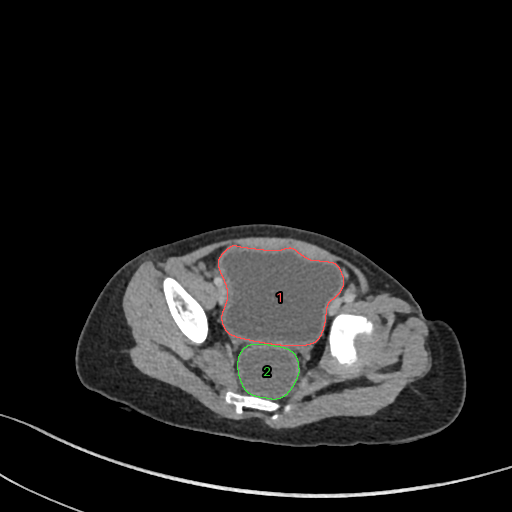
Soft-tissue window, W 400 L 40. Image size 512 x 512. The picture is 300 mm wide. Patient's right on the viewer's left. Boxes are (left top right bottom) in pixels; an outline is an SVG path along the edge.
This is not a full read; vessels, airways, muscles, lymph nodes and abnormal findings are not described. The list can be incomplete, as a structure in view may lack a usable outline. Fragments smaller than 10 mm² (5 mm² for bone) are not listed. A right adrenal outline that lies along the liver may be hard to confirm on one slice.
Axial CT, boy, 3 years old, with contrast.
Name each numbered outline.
1: bladder
2: rectum
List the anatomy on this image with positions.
Bladder at outline M232 245L264 250L290 247L311 260L333 262L339 267L343 286L328 303L323 330L315 342L306 345L271 344L236 337L225 330L221 315L227 289L218 259Z. Rectum at outline M250 344L280 346L295 354L299 372L287 394L280 398L271 399L252 395L244 389L238 375L237 361L242 349Z. The bone is at outline M169 278L178 283L201 307L207 322V333L202 341H194L190 339L180 329L174 320L164 292V282Z; outline M228 394H233L235 396L237 395L240 397L248 396L266 400L273 403L275 406L272 409H262L257 407L244 406L240 410H238L234 403H229L226 400V396Z; (330 314 371 363). The body surface (skin) is at outline M245 224L289 226L344 243L392 276L427 315L446 324L457 338L465 367V397L456 417L441 431L406 443L294 449L173 427L89 389L76 370V347L88 314L113 275L130 260L152 248L203 232Z.